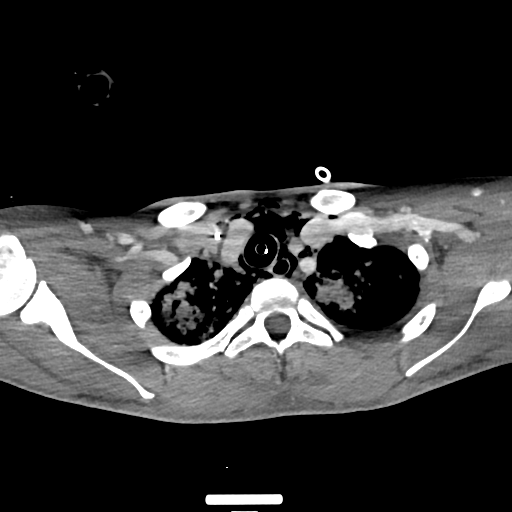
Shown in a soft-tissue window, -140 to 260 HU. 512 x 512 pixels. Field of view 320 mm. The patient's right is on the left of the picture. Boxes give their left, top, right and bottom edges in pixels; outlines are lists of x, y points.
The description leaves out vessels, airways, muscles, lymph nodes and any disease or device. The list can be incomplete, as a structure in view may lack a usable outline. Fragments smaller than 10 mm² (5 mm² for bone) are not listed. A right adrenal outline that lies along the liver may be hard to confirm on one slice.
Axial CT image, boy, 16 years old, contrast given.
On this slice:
Spinal canal at left=266, top=312, right=289, bottom=336. The right lung is at outline (262, 200) (271, 202) (264, 210) (271, 214) (271, 260) (262, 269) (267, 275) (258, 277) (252, 283) (250, 291) (217, 332) (210, 325) (199, 336) (198, 343) (179, 343) (172, 340) (159, 329) (152, 317) (152, 304) (156, 297) (160, 297) (160, 315) (166, 326) (172, 325) (182, 335) (193, 330) (203, 320) (205, 313) (195, 300) (197, 287) (190, 281) (181, 279) (180, 275) (195, 258) (203, 260) (209, 269) (218, 265) (213, 271) (213, 280) (209, 283) (212, 289) (217, 288) (216, 283) (224, 274) (225, 268) (244, 274) (246, 271) (239, 258) (244, 255) (248, 241) (256, 232) (255, 224) (249, 217) (255, 218) (259, 215) (258, 212) (253, 212). Left lung: outline (336, 236) (343, 236) (360, 248) (395, 247) (415, 267) (419, 274) (419, 292) (409, 311) (396, 322) (378, 330) (356, 331) (328, 317) (321, 304) (332, 302) (346, 310) (353, 303) (353, 296) (341, 279) (326, 279) (317, 285) (313, 297) (308, 294) (304, 282) (316, 271) (318, 253). The esophagus is at left=272, top=259, right=289, bottom=275. Skeleton at left=0, top=235, right=36, bottom=315; outline (42, 280) (62, 305) (77, 341) (96, 357) (130, 375) (146, 391) (152, 393) (152, 397) (144, 398) (135, 386) (124, 377) (60, 341) (51, 327) (45, 322) (24, 323) (22, 321) (20, 313) (33, 297); left=130, top=300, right=150, bottom=328; outline (273, 278) (290, 283) (295, 288) (297, 297) (294, 302) (283, 297) (264, 303) (261, 311) (269, 310) (274, 305) (281, 308) (292, 307) (297, 311) (298, 301) (303, 298) (328, 321) (341, 338) (336, 340) (328, 329) (298, 312) (301, 321) (330, 338) (330, 346) (296, 341) (279, 352) (275, 347) (259, 341) (229, 357) (225, 354) (228, 347) (226, 345) (221, 351) (183, 366) (166, 363) (153, 354) (152, 348) (156, 346) (197, 346) (213, 338) (242, 308) (251, 303) (254, 288) with a hole (273, 310) (286, 313) (291, 321) (288, 334) (279, 344) (270, 339) (263, 325) (264, 318) with a hole (255, 311) (259, 313) (254, 323) (228, 345) (230, 337); left=158, top=202, right=205, bottom=227; outline (187, 257) (189, 257) (190, 262) (183, 271) (171, 280) (167, 281) (163, 278) (162, 275) (167, 269) (182, 262); left=311, top=189, right=354, bottom=214; left=349, top=231, right=376, bottom=247; outline (431, 303) (435, 304) (435, 312) (427, 327) (419, 335) (407, 341) (403, 341) (402, 339) (405, 335) (403, 329) (405, 325) (424, 307); outline (502, 280) (506, 280) (510, 286) (510, 290) (505, 297) (499, 301) (484, 306) (475, 314) (466, 330) (448, 348) (424, 364) (411, 375) (406, 375) (406, 372) (412, 366) (446, 345) (458, 335) (472, 315) (478, 296) (482, 288) (488, 282); left=408, top=244, right=428, bottom=269. Outer skin contour: outline (464, 176) (510, 176) (511, 179) (509, 364) (386, 407) (227, 423) (160, 421) (68, 403) (1, 382) (0, 211) (3, 207) (51, 204) (122, 214) (177, 196) (232, 190) (270, 192) (332, 183) (405, 184).